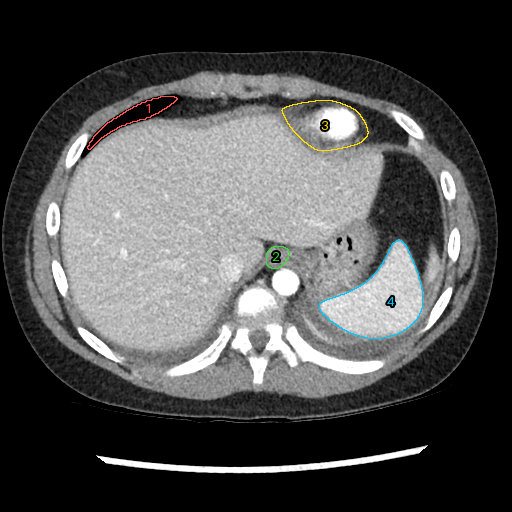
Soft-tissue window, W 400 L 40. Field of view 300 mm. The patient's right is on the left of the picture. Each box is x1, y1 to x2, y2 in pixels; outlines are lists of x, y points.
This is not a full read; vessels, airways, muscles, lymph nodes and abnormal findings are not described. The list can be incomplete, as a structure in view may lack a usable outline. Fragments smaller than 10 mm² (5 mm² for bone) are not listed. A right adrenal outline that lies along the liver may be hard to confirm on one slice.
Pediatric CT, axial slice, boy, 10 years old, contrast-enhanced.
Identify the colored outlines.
1: right lung
2: esophagus
3: heart
4: spleen
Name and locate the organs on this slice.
The liver is at outline [260, 112, 275, 113, 291, 133, 317, 155, 341, 157, 380, 151, 384, 159, 383, 171, 367, 215, 310, 247, 261, 237, 262, 257, 231, 287, 207, 331, 188, 347, 145, 353, 104, 340, 88, 325, 74, 304, 60, 246, 64, 197, 78, 166, 103, 141, 133, 126, 163, 121, 203, 127]; outline [430, 243, 432, 243, 435, 246, 439, 254, 440, 268, 434, 281, 430, 285, 426, 285, 424, 283, 424, 280, 428, 268]. Right lung: outline [160, 96, 174, 96, 177, 99, 169, 106, 150, 117, 133, 121, 118, 127, 102, 137, 90, 149, 87, 148, 93, 136, 107, 122, 141, 102]. The vertebral canal is at outline [255, 328, 262, 328, 268, 334, 268, 341, 263, 347, 256, 347, 252, 345, 248, 339, 249, 332]. The esophagus is at outline [273, 246, 283, 246, 287, 248, 289, 251, 289, 255, 286, 261, 278, 268, 271, 268, 266, 264, 266, 253]. Heart: outline [315, 100, 332, 100, 355, 109, 366, 124, 367, 136, 357, 144, 331, 150, 317, 150, 308, 145, 292, 130, 281, 110, 292, 104]. Stomach at outline [366, 221, 373, 225, 378, 241, 375, 257, 367, 273, 354, 286, 328, 297, 316, 299, 309, 289, 304, 274, 289, 262, 290, 252, 316, 248, 342, 229]. Spleen at outline [398, 239, 406, 245, 421, 283, 422, 308, 417, 319, 395, 335, 367, 338, 342, 329, 323, 315, 319, 303, 343, 294, 370, 278, 392, 243]. Bone at outline [52, 203, 54, 203, 59, 210, 60, 221, 59, 227, 56, 232, 50, 234, 48, 233, 46, 228, 46, 214, 50, 204]; outline [53, 261, 56, 261, 60, 265, 66, 277, 67, 289, 64, 295, 58, 289, 53, 276]; outline [84, 134, 86, 135, 86, 141, 78, 158, 69, 167, 66, 166, 66, 157, 69, 149, 73, 143]; outline [78, 328, 83, 328, 103, 342, 119, 360, 115, 361, 113, 359, 106, 357, 93, 348, 81, 336]; outline [223, 326, 226, 326, 228, 328, 230, 331, 230, 335, 217, 358, 213, 362, 201, 369, 198, 369, 194, 372, 187, 374, 170, 375, 168, 373, 171, 369, 189, 361, 207, 349, 219, 337]; outline [240, 328, 246, 328, 248, 330, 247, 335, 249, 342, 251, 344, 251, 347, 245, 353, 241, 351, 239, 348, 234, 348, 232, 346, 232, 342, 236, 336, 237, 331]; outline [253, 288, 261, 288, 271, 294, 275, 301, 274, 305, 276, 306, 269, 306, 264, 311, 257, 312, 255, 315, 248, 314, 245, 312, 242, 314, 239, 313, 238, 306, 240, 297, 246, 291]; outline [251, 357, 263, 358, 267, 361, 262, 375, 261, 383, 255, 383, 253, 381, 254, 371, 249, 359]; outline [268, 324, 277, 324, 281, 327, 281, 339, 295, 355, 295, 365, 292, 366, 289, 363, 288, 359, 285, 357, 280, 349, 266, 349, 266, 344, 270, 339, 270, 334, 265, 327]; outline [292, 326, 307, 344, 322, 354, 349, 361, 376, 360, 382, 362, 382, 365, 370, 372, 352, 374, 325, 367, 313, 361, 303, 360, 286, 337, 288, 329]; outline [393, 112, 398, 112, 410, 118, 420, 129, 423, 136, 421, 138, 417, 138, 411, 135, 396, 120]; outline [448, 288, 451, 288, 451, 294, 445, 307, 436, 320, 428, 328, 425, 329, 428, 324, 429, 317, 433, 307, 440, 296]; outline [444, 171, 446, 171, 452, 177, 454, 182, 455, 195, 451, 199, 448, 199, 444, 195, 441, 187, 440, 176]; outline [455, 228, 460, 236, 460, 245, 457, 257, 455, 260, 453, 260, 448, 253, 447, 245, 449, 236, 452, 230]. Body surface (skin) at outline [284, 50, 340, 52, 387, 64, 436, 93, 468, 131, 483, 161, 493, 193, 497, 254, 487, 305, 467, 352, 440, 384, 419, 397, 362, 413, 325, 419, 174, 419, 145, 415, 79, 394, 65, 384, 32, 348, 20, 326, 1, 272, 1, 213, 18, 162, 35, 127, 67, 89, 87, 75, 121, 60, 162, 52].